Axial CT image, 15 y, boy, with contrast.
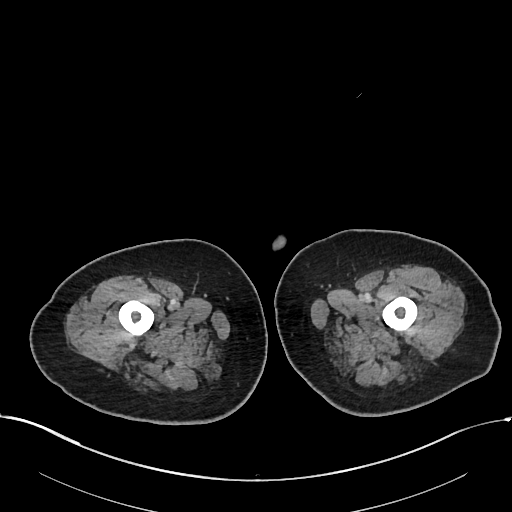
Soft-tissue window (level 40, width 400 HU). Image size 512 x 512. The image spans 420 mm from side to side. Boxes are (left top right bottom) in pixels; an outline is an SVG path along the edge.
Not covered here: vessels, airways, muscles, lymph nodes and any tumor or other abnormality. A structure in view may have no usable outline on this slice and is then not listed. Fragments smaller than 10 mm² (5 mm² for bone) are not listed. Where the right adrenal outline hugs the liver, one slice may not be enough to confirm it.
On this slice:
Gonad (testis): (272 234 286 251); about 1.2 cm² on this slice
Skeleton: (118 300 153 335); (382 296 417 330)
Outer skin contour: outline M179 238L207 242L226 252L247 275L259 297L269 328L267 354L259 380L247 400L232 413L215 421L163 425L103 413L65 393L40 370L30 348V329L39 310L58 286L85 264L131 246Z; (270 231 288 253); outline M357 228L394 230L438 242L458 254L477 273L489 291L501 326L495 356L485 373L430 403L378 417L353 415L335 407L298 374L274 327V297L280 279L291 259L306 246L338 232Z